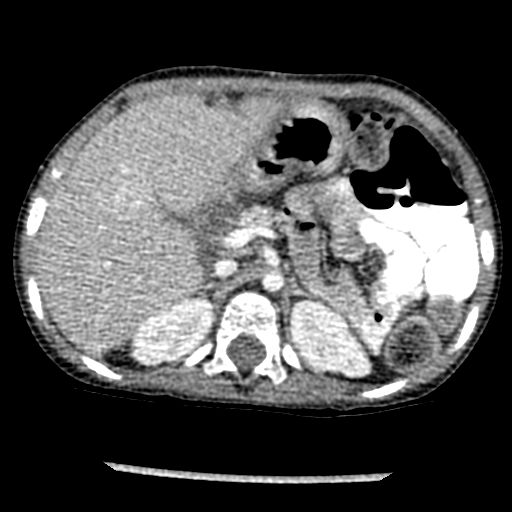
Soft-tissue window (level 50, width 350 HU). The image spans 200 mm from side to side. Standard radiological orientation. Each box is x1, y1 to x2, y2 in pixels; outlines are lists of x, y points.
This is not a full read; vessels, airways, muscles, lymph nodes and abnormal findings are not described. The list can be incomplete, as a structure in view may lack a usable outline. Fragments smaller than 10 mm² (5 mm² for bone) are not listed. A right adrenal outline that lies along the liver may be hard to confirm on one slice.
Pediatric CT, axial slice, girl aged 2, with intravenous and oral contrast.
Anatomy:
| Label | Position |
|---|---|
| Liver | outline [172, 94, 198, 95, 224, 110, 238, 110, 246, 100, 257, 96, 277, 96, 282, 102, 270, 125, 196, 206, 174, 209, 161, 205, 158, 208, 157, 213, 165, 223, 186, 231, 195, 243, 202, 272, 197, 289, 152, 312, 119, 343, 97, 352, 84, 351, 60, 330, 40, 292, 36, 241, 46, 208, 69, 167, 107, 122, 135, 104] |
| Right kidney | outline [194, 297, 208, 299, 213, 307, 211, 325, 200, 343, 186, 355, 171, 361, 147, 364, 136, 359, 131, 352, 131, 342, 141, 324, 155, 313] |
| Spinal canal | x1=227 y1=336 x2=267 y2=368 |
| Pancreas | x1=230 y1=203 x2=284 y2=231 |
| Stomach | outline [298, 99, 327, 102, 341, 115, 346, 137, 339, 162, 321, 177, 299, 175, 274, 189, 250, 189, 239, 178, 243, 159, 270, 130, 283, 109] |
| Left adrenal gland | outline [285, 272, 290, 273, 293, 281, 311, 295, 308, 296, 291, 294, 289, 296, 289, 309, 285, 322, 281, 305, 281, 295, 287, 283] |
| Small intestine | outline [406, 123, 418, 128, 430, 140, 465, 191, 477, 246, 477, 278, 468, 296, 429, 290, 416, 307, 395, 320, 373, 353, 341, 311, 300, 283, 288, 245, 288, 221, 283, 203, 287, 192, 295, 186, 318, 184, 352, 170, 381, 168, 389, 159, 393, 133] |
| Left kidney | outline [301, 300, 316, 301, 344, 320, 369, 359, 371, 365, 366, 373, 348, 377, 332, 371, 318, 372, 304, 361, 294, 345, 290, 331, 291, 310] |
| Large intestine | x1=349 y1=108 x2=401 y2=168; outline [430, 294, 448, 294, 459, 298, 461, 301, 459, 321, 456, 327, 441, 339, 438, 353, 428, 363, 411, 371, 394, 369, 383, 358, 386, 340, 401, 321, 426, 311, 425, 302] |
| Bones | x1=27 y1=198 x2=47 y2=234; x1=28 y1=279 x2=42 y2=317; x1=83 y1=356 x2=119 y2=378; x1=186 y1=344 x2=211 y2=365; outline [245, 293, 263, 297, 275, 312, 273, 322, 279, 339, 278, 354, 285, 373, 285, 377, 278, 383, 275, 383, 268, 374, 255, 371, 267, 353, 266, 346, 253, 330, 239, 332, 225, 348, 226, 355, 235, 366, 234, 370, 223, 369, 211, 374, 204, 370, 204, 365, 210, 362, 216, 353, 217, 336, 219, 330, 223, 328, 219, 319, 221, 313, 232, 298]; x1=282 y1=345 x2=298 y2=367; x1=363 y1=381 x2=404 y2=397; x1=455 y1=307 x2=478 y2=348; x1=480 y1=230 x2=493 y2=264 |
| Skin surface | outline [188, 64, 381, 76, 420, 94, 457, 129, 481, 163, 493, 191, 501, 222, 503, 265, 491, 316, 471, 352, 444, 383, 410, 403, 389, 409, 294, 411, 236, 407, 89, 385, 66, 374, 42, 350, 20, 307, 12, 269, 18, 214, 38, 167, 72, 126, 115, 88, 147, 72] |